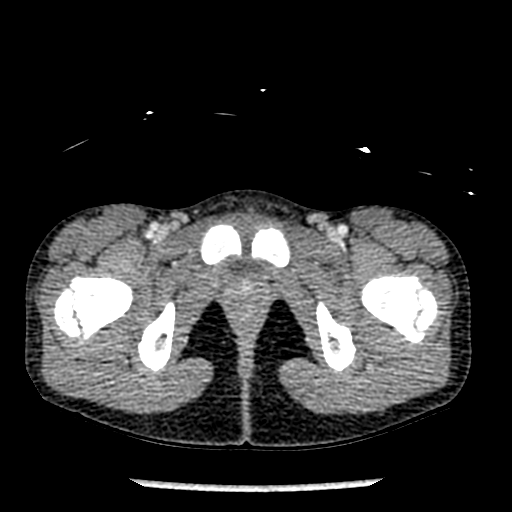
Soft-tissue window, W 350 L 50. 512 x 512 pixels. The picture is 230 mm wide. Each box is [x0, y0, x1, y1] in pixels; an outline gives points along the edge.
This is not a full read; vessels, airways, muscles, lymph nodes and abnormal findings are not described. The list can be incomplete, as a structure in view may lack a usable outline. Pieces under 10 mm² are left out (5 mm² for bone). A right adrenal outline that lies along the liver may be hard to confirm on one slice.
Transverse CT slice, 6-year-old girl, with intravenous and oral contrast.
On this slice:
Bladder: [222, 254, 270, 282]
Rectum: [230, 286, 261, 324]
Upper right femur: outline 80,280 118,281 128,288 131,298 128,307 121,314 104,323 82,340 73,341 58,323 57,304 68,287
Upper left femur: outline 383,278 413,278 431,296 435,315 424,335 413,338 367,307 363,295 365,290 374,280
Remaining bones: [138, 303, 175, 371]; [202, 225, 241, 264]; [252, 228, 288, 266]; outline 320,304 327,309 336,323 349,330 351,340 355,348 351,363 339,371 327,363 323,355 324,352 321,348 321,338 316,316 316,311
Body surface (skin): outline 231,190 261,190 321,209 392,206 414,212 438,227 457,249 470,289 471,360 457,394 441,407 373,437 334,447 299,451 266,451 247,447 192,449 161,445 105,429 52,405 34,382 24,349 26,280 32,258 45,236 63,219 95,206 139,204 173,208